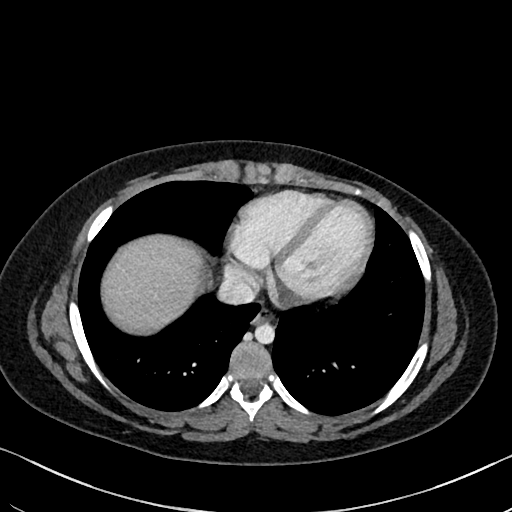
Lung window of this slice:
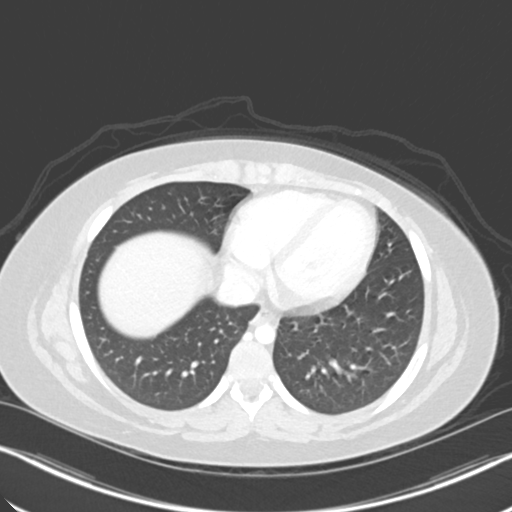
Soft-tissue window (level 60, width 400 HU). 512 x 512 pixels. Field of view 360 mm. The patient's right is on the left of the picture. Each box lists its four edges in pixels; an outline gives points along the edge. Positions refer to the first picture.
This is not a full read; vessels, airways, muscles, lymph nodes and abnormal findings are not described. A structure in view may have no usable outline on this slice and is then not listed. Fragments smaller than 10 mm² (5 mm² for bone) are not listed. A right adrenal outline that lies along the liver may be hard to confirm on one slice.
CT, axial slice, 9-year-old female, contrast given.
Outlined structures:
Spinal canal: outline (244, 380) (255, 380) (260, 386) (259, 392) (255, 394) (242, 393) (240, 389) (240, 384). Right lung at outline (167, 182) (227, 182) (248, 188) (251, 194) (236, 206) (221, 245) (214, 253) (193, 237) (171, 231) (142, 233) (117, 245) (105, 262) (97, 285) (99, 305) (105, 319) (126, 336) (151, 338) (179, 320) (205, 296) (212, 296) (225, 306) (256, 304) (259, 307) (231, 350) (227, 367) (213, 390) (198, 403) (172, 411) (145, 405) (114, 384) (90, 348) (78, 303) (80, 275) (92, 241) (125, 202). The left lung is at outline (377, 208) (403, 231) (415, 255) (423, 279) (421, 330) (403, 372) (380, 397) (344, 413) (319, 413) (301, 403) (276, 372) (272, 360) (276, 329) (285, 313) (300, 316) (319, 314) (338, 305) (358, 284) (366, 274) (376, 245) with a hole (333, 359) (340, 366) (339, 372) (329, 364). The heart is at outline (283, 190) (319, 192) (330, 199) (349, 199) (359, 203) (370, 214) (374, 240) (365, 270) (342, 296) (329, 295) (279, 309) (272, 303) (266, 288) (255, 292) (244, 281) (223, 275) (222, 247) (238, 210) (252, 200). The esophagus is at outline (264, 309) (268, 310) (273, 315) (272, 319) (264, 324) (252, 324) (251, 322). Liver at outline (152, 235) (176, 237) (202, 249) (210, 257) (213, 282) (159, 330) (150, 334) (129, 333) (106, 313) (101, 295) (102, 278) (122, 246). Bones: outline (71, 304) (74, 304) (77, 308) (85, 340) (89, 348) (95, 368) (104, 382) (103, 383) (92, 371) (78, 347) (70, 322); outline (109, 207) (111, 208) (111, 213) (108, 218) (95, 235) (89, 240) (88, 232) (94, 220) (102, 211); outline (228, 376) (231, 376) (232, 378) (231, 380) (227, 381) (227, 387) (220, 396) (210, 404) (201, 407) (200, 405) (216, 389) (222, 379) (224, 377) (226, 379); outline (236, 383) (242, 394) (242, 399) (245, 402) (256, 402) (259, 399) (259, 395) (265, 385) (272, 392) (269, 398) (256, 411) (251, 420) (249, 418) (249, 414) (232, 397) (230, 393) (232, 387); outline (271, 375) (275, 379) (277, 377) (279, 379) (279, 381) (287, 392) (307, 411) (306, 413) (301, 412) (292, 407) (282, 398) (275, 389) (274, 382) (269, 378); outline (423, 345) (426, 346) (425, 356) (414, 378) (394, 401) (377, 412) (377, 408) (387, 398) (390, 391) (402, 376) (417, 351); outline (411, 232) (418, 237) (425, 250) (430, 270) (430, 275) (428, 279) (425, 277) (420, 267) (420, 264) (412, 246) (410, 239). Skin surface at outline (206, 140) (278, 142) (337, 156) (411, 192) (457, 229) (489, 277) (496, 303) (497, 333) (491, 361) (481, 384) (453, 416) (416, 437) (341, 459) (294, 465) (223, 465) (162, 457) (80, 431) (29, 405) (1, 377) (1, 266) (38, 217) (73, 184) (110, 162) (146, 150).